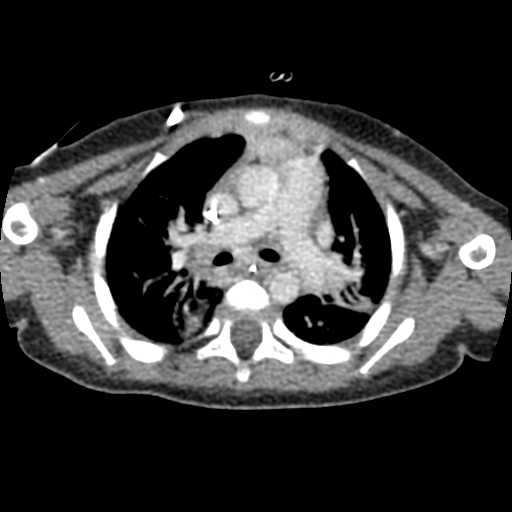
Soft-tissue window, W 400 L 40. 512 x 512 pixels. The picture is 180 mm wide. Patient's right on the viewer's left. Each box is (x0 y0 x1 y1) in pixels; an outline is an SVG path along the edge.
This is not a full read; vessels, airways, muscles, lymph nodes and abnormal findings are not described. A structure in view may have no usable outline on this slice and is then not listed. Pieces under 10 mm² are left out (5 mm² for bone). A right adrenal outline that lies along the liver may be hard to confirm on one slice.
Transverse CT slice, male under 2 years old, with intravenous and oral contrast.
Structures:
| Structure | Location |
|---|---|
| Vertebral canal | (230 318 263 355) |
| Right lung | outline M224 136H235L241 141L239 153L205 192L198 217L188 219L182 205L175 215H166V234L161 236V244L166 249L169 265L141 283L144 292L163 278L172 277L161 297H173L170 322L176 339H155L127 321L112 293L107 257L114 225L122 208L151 172L193 142Z; area 14.4 cm² |
| Left lung | outline M307 295L316 296L322 301L328 297L339 306L363 312L368 316L367 321L357 333L335 343L318 344L304 340L287 327L284 322L283 311L298 298Z; outline M327 150L339 155L361 177L385 220L390 244V270L385 289L376 301L358 290L362 274L359 263L355 260L347 263L332 248L335 233L327 208L328 177L321 159Z; area 11.0 cm² |
| Heart | outline M278 133L291 137L310 150L323 165L325 201L318 220L308 228L281 239L247 236L208 225L203 214L210 191L249 147Z; area 11.8 cm² |
| Esophagus | (234 260 266 279) |
| Bone | (3 203 37 244); outline M76 306H79L84 310L100 341L113 358L114 362L112 364H109L106 361V359L96 345L76 325L72 315L73 309Z; (94 270 117 327); (95 205 115 259); (121 338 163 362); (198 320 238 363); (226 280 268 309); (246 112 268 123); (254 322 293 363); outline M278 319L289 332L303 342L316 346H335L346 350L349 353V357L344 361L335 363H320L307 358L299 348H296L288 343L274 332L273 326Z; (360 302 389 345); outline M407 318H411L413 320V329L411 333L405 339L392 346L376 360L365 373L361 372L360 369L375 355L391 337L399 325Z; (388 207 403 274); (459 234 495 269) |
| Body surface (skin) | outline M246 93H275L334 102L375 116L414 138L475 187L510 210L511 282L507 300L510 310L487 352L436 381L386 397L327 407L244 410L208 408L147 395L91 389L47 369L27 354L1 310L4 300L0 282V229L5 206L1 205V200L19 171L41 153L122 116L171 102Z |